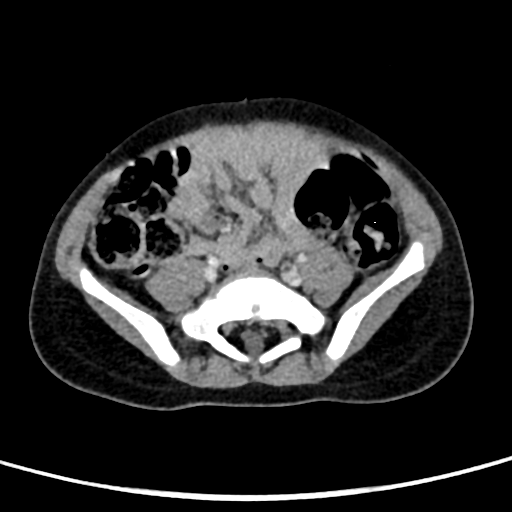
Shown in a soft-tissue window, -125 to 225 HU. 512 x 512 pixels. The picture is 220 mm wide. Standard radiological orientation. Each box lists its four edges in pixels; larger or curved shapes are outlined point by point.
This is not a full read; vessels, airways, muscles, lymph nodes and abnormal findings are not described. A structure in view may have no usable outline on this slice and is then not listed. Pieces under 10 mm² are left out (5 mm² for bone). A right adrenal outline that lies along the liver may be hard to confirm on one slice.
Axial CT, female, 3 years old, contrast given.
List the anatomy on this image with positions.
Large intestine: outline (179, 143) (190, 149) (191, 166) (179, 181) (169, 210) (186, 238) (184, 252) (155, 265) (146, 276) (139, 278) (131, 278) (121, 270) (104, 266) (94, 258) (89, 246) (92, 222) (99, 205) (129, 162); outline (279, 242) (285, 243) (286, 247) (279, 262) (275, 265) (258, 265) (231, 272) (223, 271) (220, 266) (221, 262) (225, 259) (239, 258) (255, 254) (264, 254); outline (357, 149) (370, 155) (386, 176) (397, 205) (400, 229) (394, 255) (385, 263) (361, 272) (347, 265) (339, 236) (330, 241) (319, 241) (302, 227) (291, 209) (294, 194) (313, 167) (321, 164) (332, 151)
Small intestine: outline (262, 126) (318, 134) (353, 147) (330, 150) (320, 163) (310, 167) (290, 200) (289, 208) (297, 223) (323, 245) (290, 252) (288, 244) (280, 240) (264, 252) (241, 256) (187, 255) (188, 231) (171, 208) (181, 181) (193, 165) (192, 144) (214, 132)
Skeleton: outline (83, 269) (87, 270) (95, 280) (111, 294) (151, 316) (159, 323) (179, 359) (173, 365) (161, 360) (132, 323) (112, 306) (86, 291) (80, 277) (80, 272); outline (249, 277) (273, 279) (305, 298) (323, 316) (321, 327) (314, 333) (302, 332) (287, 319) (263, 319) (258, 315) (221, 323) (217, 332) (244, 355) (248, 359) (246, 361) (231, 357) (208, 341) (193, 337) (184, 330) (182, 319) (186, 315) (195, 312) (206, 300) (214, 299) (231, 282); left=260, top=338, right=300, bottom=362; outline (415, 242) (422, 245) (424, 266) (384, 291) (369, 306) (363, 315) (342, 355) (336, 359) (330, 357) (327, 350) (344, 313) (380, 286) (398, 268)
Outer skin contour: outline (256, 96) (310, 98) (354, 116) (404, 153) (439, 192) (457, 225) (473, 289) (471, 330) (458, 360) (430, 387) (385, 403) (321, 401) (283, 407) (204, 406) (155, 411) (103, 399) (65, 383) (40, 358) (29, 323) (36, 269) (49, 228) (61, 206) (77, 184) (116, 145) (147, 122) (192, 104)